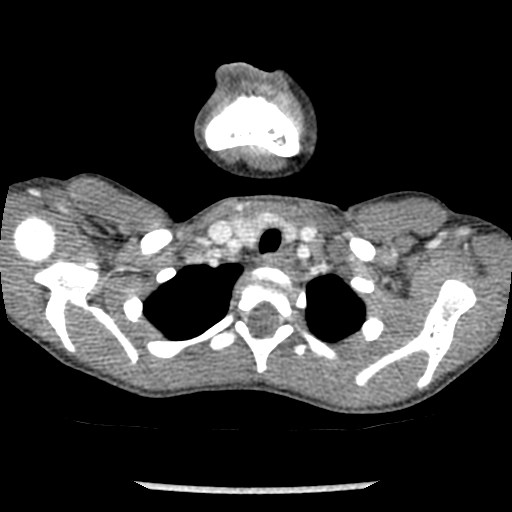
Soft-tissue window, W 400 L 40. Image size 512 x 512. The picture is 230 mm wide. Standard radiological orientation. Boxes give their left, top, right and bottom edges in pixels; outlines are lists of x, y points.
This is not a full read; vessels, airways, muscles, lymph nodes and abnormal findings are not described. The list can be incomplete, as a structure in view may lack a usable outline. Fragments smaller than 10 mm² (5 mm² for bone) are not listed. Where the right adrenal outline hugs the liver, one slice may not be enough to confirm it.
CT, axial slice, 6 y, female, IV and oral contrast given.
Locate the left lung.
Outline (330, 275) (336, 276) (363, 306) (361, 324) (354, 331) (338, 339) (324, 339) (317, 335) (310, 328) (306, 317) (308, 285) (317, 278).
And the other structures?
- Right lung: outline (224, 264) (237, 264) (241, 270) (231, 286) (224, 315) (200, 333) (186, 339) (174, 339) (144, 312) (146, 301) (187, 266) (207, 266) (215, 269)
- Vertebral canal: left=249, top=302, right=276, bottom=339
- Esophagus: left=261, top=245, right=292, bottom=263
- Bone: left=14, top=218, right=54, bottom=260; outline (87, 260) (93, 260) (97, 266) (97, 279) (85, 296) (86, 307) (73, 303) (69, 299) (64, 303) (65, 330) (74, 347) (71, 351) (64, 345) (60, 336) (46, 318) (45, 312) (52, 290) (34, 278) (38, 273) (59, 261) (80, 265); outline (92, 307) (99, 308) (112, 320) (120, 333) (136, 351) (137, 359) (135, 362) (132, 361) (125, 348) (115, 334) (90, 309); left=124, top=297, right=141, bottom=321; left=141, top=229, right=171, bottom=254; outline (230, 315) (232, 317) (230, 323) (218, 332) (219, 334) (225, 332) (233, 336) (232, 342) (224, 347) (214, 349) (210, 345) (212, 338) (209, 337) (182, 347) (171, 357) (159, 357) (152, 353) (149, 349) (148, 345) (151, 342) (155, 341) (181, 342) (196, 338); left=156, top=268, right=175, bottom=282; outline (241, 100) (261, 101) (273, 106) (293, 129) (296, 142) (295, 151) (290, 155) (280, 155) (264, 145) (252, 142) (239, 143) (220, 149) (213, 148) (208, 142) (209, 128) (217, 118); outline (239, 321) (245, 324) (248, 329) (250, 337) (256, 341) (272, 338) (280, 326) (289, 325) (292, 328) (291, 333) (279, 342) (269, 352) (265, 360) (266, 367) (261, 372) (259, 372) (257, 369) (257, 363) (254, 353) (241, 334) (235, 328) (236, 323); outline (255, 285) (265, 290) (268, 289) (272, 293) (275, 292) (283, 295) (289, 303) (291, 310) (289, 315) (283, 316) (271, 302) (265, 299) (259, 301) (248, 311) (241, 309) (238, 305) (241, 299) (242, 292) (248, 286); left=253, top=267, right=287, bottom=284; left=296, top=346, right=304, bottom=354; left=298, top=294, right=304, bottom=305; left=306, top=335, right=332, bottom=357; left=350, top=238, right=375, bottom=260; left=351, top=277, right=373, bottom=292; outline (446, 280) (457, 280) (464, 283) (472, 290) (476, 299) (474, 304) (457, 319) (449, 347) (437, 363) (430, 380) (422, 386) (417, 384) (425, 373) (430, 357) (425, 349) (420, 348) (386, 363) (359, 385) (356, 378) (364, 370) (396, 350) (405, 347) (420, 335); left=363, top=317, right=382, bottom=340
- Body surface (skin): outline (237, 63) (288, 74) (303, 88) (313, 105) (317, 119) (315, 148) (307, 163) (282, 184) (288, 192) (338, 205) (399, 191) (420, 192) (510, 232) (510, 304) (498, 334) (479, 360) (434, 395) (405, 409) (382, 414) (338, 413) (280, 395) (249, 390) (148, 397) (118, 388) (59, 361) (25, 335) (8, 316) (1, 304) (1, 207) (19, 183) (38, 177) (96, 174) (129, 188) (177, 216) (191, 215) (248, 188) (246, 182) (206, 155) (195, 132) (199, 112) (218, 72)